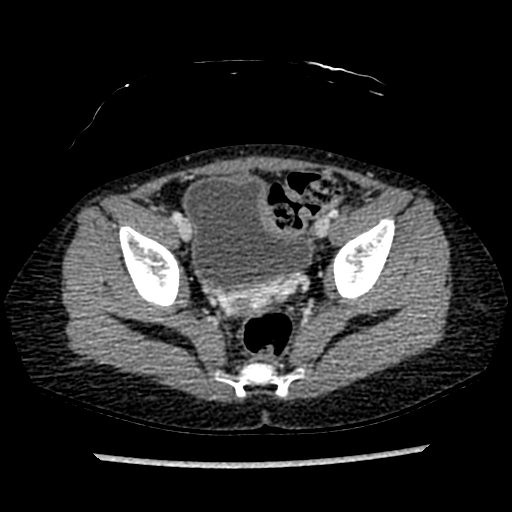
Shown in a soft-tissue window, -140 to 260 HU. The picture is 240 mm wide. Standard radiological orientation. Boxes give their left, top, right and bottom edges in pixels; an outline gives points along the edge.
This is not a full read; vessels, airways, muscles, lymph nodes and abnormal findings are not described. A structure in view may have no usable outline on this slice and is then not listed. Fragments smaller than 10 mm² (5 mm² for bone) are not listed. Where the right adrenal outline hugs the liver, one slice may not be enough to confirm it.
Axial CT image, girl, 5 years old, IV and oral contrast given.
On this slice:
Large intestine: outline (297, 171) (330, 175) (342, 188) (343, 196) (327, 214) (305, 229) (296, 233) (273, 232) (264, 225) (262, 219) (264, 196) (276, 180). Urinary bladder at outline (224, 175) (255, 176) (263, 182) (258, 211) (261, 225) (268, 234) (303, 236) (311, 243) (312, 256) (303, 269) (239, 288) (211, 285) (200, 277) (192, 260) (192, 229) (184, 213) (183, 202) (195, 182). The rectum is at outline (275, 299) (281, 302) (294, 317) (296, 327) (293, 343) (288, 355) (280, 362) (265, 363) (256, 361) (243, 350) (240, 329) (244, 319) (249, 314). Uterus and cervix at outline (288, 278) (294, 278) (298, 282) (296, 288) (292, 292) (285, 295) (271, 297) (249, 311) (227, 313) (224, 311) (217, 298) (217, 293) (221, 290) (242, 289). Skeleton at outline (123, 226) (128, 226) (153, 240) (172, 255) (178, 267) (179, 277) (178, 290) (171, 304) (161, 306) (146, 300) (138, 292) (128, 271) (121, 246) (120, 229); outline (253, 364) (264, 364) (270, 366) (272, 371) (271, 375) (278, 378) (283, 375) (289, 374) (297, 367) (304, 370) (301, 375) (302, 376) (293, 379) (289, 383) (287, 387) (287, 393) (283, 396) (280, 396) (276, 393) (278, 385) (272, 381) (271, 377) (262, 382) (256, 382) (248, 379) (247, 382) (242, 386) (245, 393) (243, 396) (238, 396) (236, 394) (235, 388) (231, 384) (224, 383) (216, 379) (216, 374) (220, 370) (232, 376) (243, 376) (244, 374) (242, 371) (247, 366); outline (383, 219) (392, 221) (394, 228) (388, 254) (379, 275) (367, 291) (355, 298) (344, 297) (335, 284) (334, 260) (348, 242) (370, 230). Outer skin contour: outline (239, 144) (289, 144) (334, 152) (403, 173) (440, 195) (482, 241) (495, 262) (507, 295) (497, 338) (481, 370) (466, 381) (397, 413) (344, 427) (303, 431) (264, 428) (203, 432) (168, 427) (104, 411) (39, 385) (19, 351) (5, 301) (16, 275) (38, 244) (78, 200) (106, 182) (186, 154).